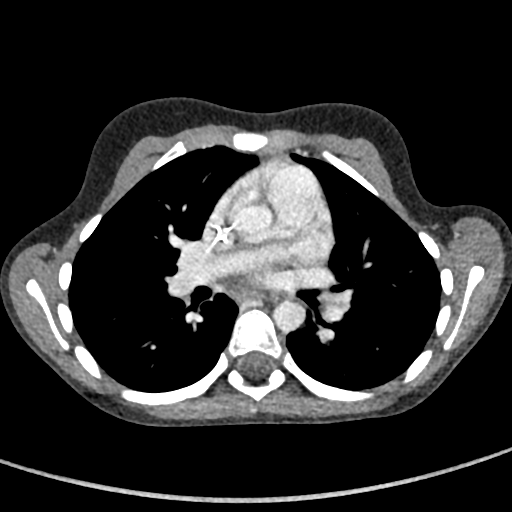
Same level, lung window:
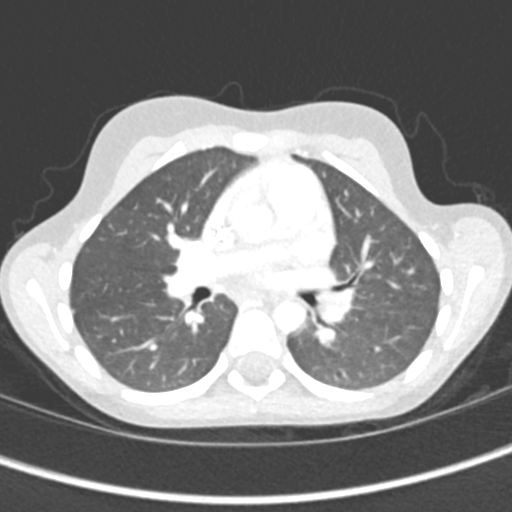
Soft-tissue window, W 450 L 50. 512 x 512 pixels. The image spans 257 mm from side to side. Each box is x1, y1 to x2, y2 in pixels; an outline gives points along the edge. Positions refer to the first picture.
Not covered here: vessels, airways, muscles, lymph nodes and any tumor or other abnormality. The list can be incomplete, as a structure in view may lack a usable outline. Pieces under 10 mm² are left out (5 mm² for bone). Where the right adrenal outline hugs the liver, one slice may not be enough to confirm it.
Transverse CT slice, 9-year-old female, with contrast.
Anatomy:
- Right lung: outline [216, 146, 250, 156, 253, 162, 219, 194, 198, 237, 183, 237, 174, 230, 171, 221, 167, 224, 165, 239, 178, 253, 173, 262, 174, 271, 161, 278, 165, 283, 165, 293, 181, 303, 179, 315, 191, 327, 193, 334, 204, 322, 202, 305, 205, 302, 212, 302, 219, 294, 230, 300, 237, 312, 229, 337, 213, 366, 191, 383, 164, 391, 135, 389, 113, 377, 100, 364, 76, 327, 74, 310, 70, 305, 74, 261, 102, 219, 137, 184, 177, 158] with a hole [152, 337, 158, 346, 155, 350, 128, 349]
- Heart: outline [277, 155, 302, 166, 317, 181, 332, 231, 331, 251, 320, 262, 300, 263, 272, 258, 251, 266, 226, 257, 211, 247, 203, 236, 212, 211, 230, 187, 262, 162]
- Esophagus: x1=239 y1=289 x2=266 y2=300
- Spinal canal: x1=240 y1=350 x2=271 y2=381
- Left lung: outline [309, 158, 332, 166, 390, 210, 417, 237, 439, 275, 437, 314, 423, 346, 402, 371, 376, 385, 350, 389, 325, 383, 296, 362, 286, 343, 290, 335, 296, 336, 312, 325, 312, 335, 323, 346, 331, 348, 336, 339, 336, 326, 354, 307, 352, 301, 358, 279, 374, 264, 366, 257, 373, 241, 368, 234, 361, 245, 361, 260, 356, 273, 351, 273, 347, 264, 345, 270, 349, 275, 341, 278, 330, 266, 332, 251, 338, 243, 334, 218, 322, 182, 302, 161]
- Bones: outline [31, 279, 35, 280, 39, 286, 49, 308, 53, 322, 61, 337, 68, 344, 67, 349, 63, 348, 55, 337, 50, 327, 46, 314, 39, 302, 27, 291, 26, 284]; x1=57 y1=303 x2=72 y2=332; x1=58 y1=262 x2=71 y2=289; outline [77, 346, 81, 346, 84, 348, 93, 358, 100, 375, 99, 377, 93, 376, 80, 363, 75, 354, 75, 349]; x1=79 y1=214 x2=101 y2=241; outline [223, 353, 227, 359, 227, 366, 199, 395, 170, 404, 150, 405, 130, 401, 126, 399, 122, 394, 125, 390, 144, 393, 163, 393, 190, 386, 206, 376, 218, 363, 220, 356]; x1=154 y1=141 x2=186 y2=168; outline [277, 369, 284, 375, 283, 381, 276, 388, 270, 390, 259, 400, 256, 400, 250, 395, 240, 391, 233, 386, 228, 380, 229, 374, 233, 370, 235, 370, 241, 376, 243, 380, 242, 384, 244, 386, 267, 386, 269, 384, 270, 375, 274, 370]; x1=229 y1=309 x2=281 y2=357; x1=233 y1=133 x2=267 y2=151; outline [287, 353, 289, 354, 297, 367, 312, 379, 327, 386, 352, 392, 363, 392, 370, 395, 363, 399, 352, 401, 331, 400, 326, 397, 317, 395, 304, 385, 284, 365, 284, 358]; outline [325, 151, 354, 169, 372, 185, 376, 190, 377, 194, 370, 191, 358, 181, 331, 163, 323, 155]; x1=405 y1=350 x2=431 y2=381; x1=419 y1=232 x2=439 y2=257; x1=436 y1=306 x2=450 y2=335; x1=440 y1=269 x2=453 y2=294; outline [474, 266, 480, 266, 483, 268, 484, 274, 472, 290, 459, 324, 457, 333, 451, 345, 449, 348, 445, 349, 444, 344, 454, 329, 462, 309, 469, 271]
- Skin surface: outline [169, 97, 194, 98, 256, 112, 318, 103, 346, 103, 368, 108, 387, 119, 401, 136, 417, 186, 429, 200, 446, 206, 480, 206, 510, 224, 510, 296, 480, 339, 430, 395, 394, 415, 346, 422, 149, 426, 121, 419, 95, 406, 29, 347, 1, 308, 1, 259, 25, 235, 73, 199, 98, 137, 117, 115, 136, 104]